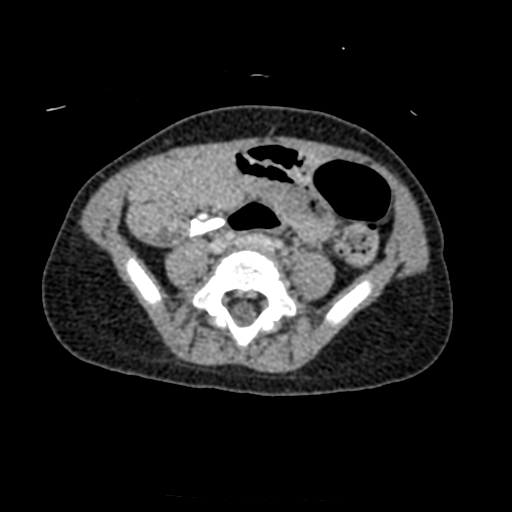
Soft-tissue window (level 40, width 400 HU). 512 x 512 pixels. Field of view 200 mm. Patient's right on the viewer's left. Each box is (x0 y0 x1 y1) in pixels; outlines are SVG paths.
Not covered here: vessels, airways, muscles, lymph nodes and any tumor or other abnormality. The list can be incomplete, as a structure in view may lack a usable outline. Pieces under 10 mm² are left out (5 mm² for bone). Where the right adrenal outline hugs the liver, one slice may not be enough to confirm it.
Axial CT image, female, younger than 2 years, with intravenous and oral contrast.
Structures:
Small intestine at outline M263 142H279L323 157L312 168L307 183L287 185L271 201L250 197L226 214L221 227L187 237L174 245L148 243L128 226L125 220L128 190L138 174L151 164L167 158L211 154Z. Large intestine at outline M334 157L372 166L387 179L392 189L391 209L379 226L378 250L368 264L354 267L344 262L334 252L332 239L311 244L288 227L278 233L264 230L239 232L227 224L229 214L248 201L259 199L271 205L285 188L308 186L316 166Z. Bones at outline M130 259H133L137 263L155 286L160 297L155 302L151 303L147 300L142 295L132 280L127 270V264Z; outline M248 250L264 256L273 263L279 275L278 279L295 306V312L292 315L282 314L273 322L270 329L260 328L245 345H241L227 324L218 325L216 317L204 307L195 305L193 300L215 275L224 258Z with a hole M234 288L258 290L268 298L269 305L250 326L238 327L221 304L223 293Z; outline M365 281L369 284V292L367 295L338 322L334 323L329 320L327 318V315L334 305L358 285Z. Skin surface at outline M234 105L303 108L347 120L386 144L419 181L439 220L452 295L449 336L440 354L425 369L406 379L368 389L306 396H265L188 387L119 373L78 358L56 338L44 312L42 278L58 230L80 188L110 161L166 126L199 112Z.